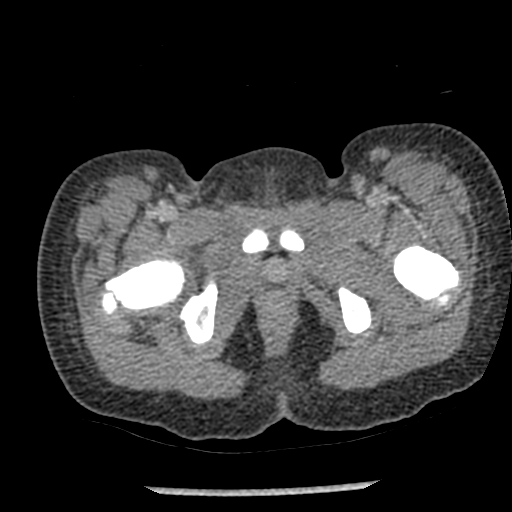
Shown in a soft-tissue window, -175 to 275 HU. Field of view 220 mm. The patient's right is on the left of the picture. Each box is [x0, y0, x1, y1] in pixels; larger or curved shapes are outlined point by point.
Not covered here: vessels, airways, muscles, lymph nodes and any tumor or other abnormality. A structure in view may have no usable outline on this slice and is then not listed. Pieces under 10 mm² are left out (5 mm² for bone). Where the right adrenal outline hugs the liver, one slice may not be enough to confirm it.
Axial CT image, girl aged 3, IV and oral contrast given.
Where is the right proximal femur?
Outline 161,258 176,260 183,268 185,280 179,295 169,303 144,309 125,307 118,302 114,311 110,315 106,315 101,302 106,284 119,278 132,268; 5.9 cm².
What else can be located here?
- Rectum: outline 264,288 298,292 297,310 291,339 287,351 281,358 274,358 266,354 256,318 253,299 255,294; 4.5 cm²
- Left proximal femur: outline 409,247 425,248 444,258 455,267 459,282 447,306 442,307 437,305 433,299 422,298 400,282 394,274 396,256 402,249; 5.0 cm²
- Other bones: outline 211,282 215,285 217,290 213,333 207,341 197,344 190,338 185,327 185,322 180,317 180,314 189,299 192,296 202,293; [242, 229, 268, 252]; [280, 230, 304, 251]; outline 341,287 363,298 369,309 371,318 370,325 359,333 349,331 344,323 338,293 338,290
- Skin surface: outline 414,122 442,124 471,139 493,166 510,207 507,211 511,239 507,299 510,304 489,359 473,383 407,418 370,429 329,432 283,423 245,439 216,441 190,440 157,428 100,415 85,408 70,394 53,365 42,332 36,272 40,239 50,205 63,181 78,166 111,152 153,149 170,154 191,170 202,171 233,156 269,147 297,150 331,165 359,134 379,126